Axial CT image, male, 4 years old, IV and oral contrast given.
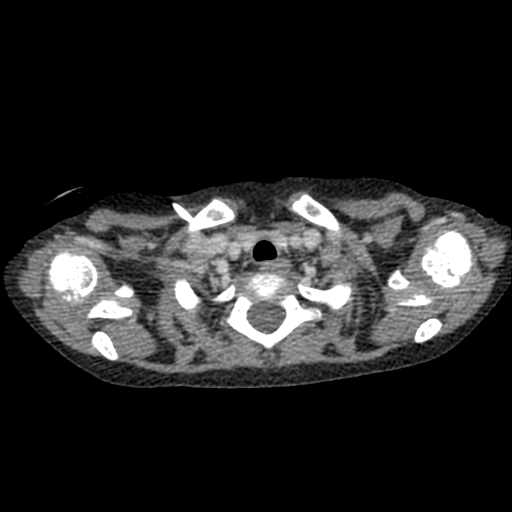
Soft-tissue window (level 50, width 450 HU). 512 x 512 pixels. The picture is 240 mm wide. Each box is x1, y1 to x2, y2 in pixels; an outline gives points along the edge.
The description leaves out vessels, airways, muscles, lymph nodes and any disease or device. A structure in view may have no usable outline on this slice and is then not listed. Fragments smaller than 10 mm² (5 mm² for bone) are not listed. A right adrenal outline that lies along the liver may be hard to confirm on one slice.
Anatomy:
Vertebral canal: x1=248 y1=302 x2=284 y2=332
Esophagus: x1=267 y1=258 x2=290 y2=273
Bone: x1=49 y1=252 x2=97 y2=299; x1=88 y1=300 x2=131 y2=318; x1=92 y1=332 x2=117 y2=359; x1=115 y1=286 x2=132 y2=297; x1=175 y1=280 x2=198 y2=309; x1=195 y1=199 x2=233 y2=226; x1=216 y1=285 x2=234 y2=300; outline [241, 295, 247, 298, 251, 303, 246, 311, 246, 319, 248, 323, 254, 329, 264, 334, 273, 333, 285, 319, 286, 310, 281, 302, 286, 296, 292, 295, 303, 309, 316, 308, 320, 315, 313, 319, 303, 321, 281, 339, 267, 347, 238, 331, 227, 321, 235, 303]; x1=250 y1=275 x2=282 y2=297; outline [303, 195, 307, 195, 323, 206, 333, 216, 338, 224, 338, 229, 336, 231, 310, 221, 293, 209, 293, 204]; outline [299, 284, 306, 285, 310, 288, 319, 290, 328, 290, 339, 284, 348, 286, 350, 289, 349, 298, 340, 307, 334, 308, 325, 301, 316, 301, 305, 297, 298, 288]; x1=389 y1=271 x2=408 y2=289; x1=400 y1=294 x2=430 y2=305; x1=415 y1=318 x2=441 y2=341; x1=422 y1=231 x2=471 y2=287
Body surface (skin): outline [293, 176, 382, 178, 424, 194, 458, 202, 510, 226, 510, 289, 455, 346, 416, 365, 295, 386, 201, 388, 130, 387, 95, 377, 65, 358, 39, 335, 1, 288, 1, 267, 28, 240, 107, 196, 124, 192, 175, 194, 232, 182]